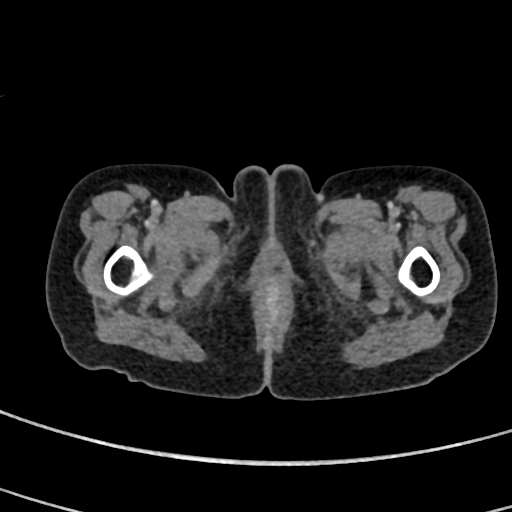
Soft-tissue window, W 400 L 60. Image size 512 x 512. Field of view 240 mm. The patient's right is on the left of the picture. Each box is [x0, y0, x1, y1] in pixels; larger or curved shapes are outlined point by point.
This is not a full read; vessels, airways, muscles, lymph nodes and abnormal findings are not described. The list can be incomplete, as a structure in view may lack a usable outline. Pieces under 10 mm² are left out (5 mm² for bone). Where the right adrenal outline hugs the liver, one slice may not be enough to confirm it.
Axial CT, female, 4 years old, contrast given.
On this slice:
[{"structure": "right proximal femur", "location": ["[103, 246, 150, 294]"], "area": "3.6 cm²"},
{"structure": "left proximal femur", "location": ["[397, 246, 439, 295]"], "area": "3.2 cm²"},
{"structure": "skin surface", "location": ["outline 131,163 189,166 220,180 228,180 250,167 281,165 298,167 316,179 355,168 381,165 425,165 447,170 475,191 487,217 497,276 497,305 489,336 469,358 425,385 406,391 330,401 293,401 265,395 237,399 198,397 155,389 115,373 86,368 69,356 48,312 46,268 50,246 60,211 74,186 96,170"]}]